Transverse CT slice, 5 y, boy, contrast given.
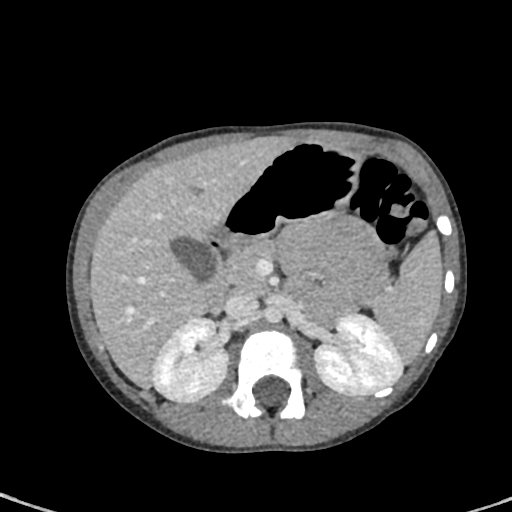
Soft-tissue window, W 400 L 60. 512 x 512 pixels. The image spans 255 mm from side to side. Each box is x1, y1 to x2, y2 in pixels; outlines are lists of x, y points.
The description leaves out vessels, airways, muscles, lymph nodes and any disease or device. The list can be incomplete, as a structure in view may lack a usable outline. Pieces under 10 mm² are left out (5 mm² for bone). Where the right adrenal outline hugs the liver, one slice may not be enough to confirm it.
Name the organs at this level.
Liver, right kidney, gallbladder, duodenum, stomach, pancreas, spinal canal, small intestine, left kidney, large intestine and spleen.
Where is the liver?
Outline [277, 136, 293, 139, 261, 166, 218, 220, 207, 228, 209, 238, 206, 241, 187, 233, 176, 233, 166, 240, 175, 261, 201, 285, 207, 309, 184, 318, 171, 330, 151, 357, 151, 385, 147, 388, 137, 384, 110, 354, 92, 301, 93, 251, 104, 223, 126, 191, 151, 170, 218, 146].
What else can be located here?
- Right kidney: outline [194, 318, 205, 318, 215, 324, 213, 347, 227, 352, 228, 363, 223, 380, 211, 393, 193, 401, 179, 402, 162, 395, 156, 389, 152, 363, 170, 335, 185, 321]
- Gallbladder: x1=168 y1=235 x2=216 y2=281
- Duodenum: x1=206 y1=239 x2=227 y2=315
- Stomach: outline [298, 140, 323, 142, 357, 154, 359, 164, 353, 190, 336, 212, 317, 219, 283, 223, 273, 234, 230, 258, 223, 242, 214, 237, 210, 229, 265, 165]
- Pancreas: x1=226 y1=240 x2=275 y2=297; outline [383, 266, 386, 266, 388, 270, 388, 283, 385, 287, 375, 294, 371, 305, 363, 305, 361, 303, 361, 298, 371, 275, 377, 268]
- Spinal canal: x1=254 y1=376 x2=287 y2=405
- Small intestine: outline [339, 214, 368, 224, 375, 238, 388, 248, 389, 255, 387, 262, 377, 265, 368, 276, 357, 308, 339, 314, 332, 327, 326, 328, 312, 322, 300, 305, 285, 293, 285, 276, 276, 261, 276, 240, 288, 225] with a hole [304, 267, 324, 271, 327, 283, 319, 286, 302, 280, 299, 276]
- Left kidney: outline [345, 314, 359, 314, 371, 319, 389, 337, 403, 366, 401, 376, 393, 384, 369, 395, 352, 396, 332, 389, 320, 378, 314, 363, 314, 352, 319, 346, 329, 344, 344, 351, 351, 351, 360, 344, 355, 336, 336, 328, 338, 318]
- Large intestine: outline [364, 156, 385, 158, 410, 176, 429, 206, 430, 222, 425, 231, 400, 245, 386, 245, 380, 241, 371, 223, 346, 210, 355, 191]
- Spleen: outline [433, 229, 437, 233, 440, 247, 441, 296, 437, 313, 423, 344, 415, 359, 407, 364, 389, 333, 376, 319, 374, 300, 382, 291, 396, 283, 404, 259]
- Skeleton: outline [263, 331, 282, 333, 291, 341, 295, 356, 293, 367, 301, 375, 300, 389, 304, 413, 300, 418, 281, 417, 280, 414, 287, 405, 292, 389, 285, 379, 273, 373, 260, 377, 251, 388, 254, 406, 261, 412, 259, 415, 244, 417, 239, 415, 230, 404, 223, 402, 237, 389, 241, 350, 245, 342, 251, 335]; x1=375 y1=387 x2=391 y2=397; x1=426 y1=334 x2=436 y2=352; x1=437 y1=216 x2=451 y2=234; x1=445 y1=271 x2=453 y2=292
- Outer skin contour: outline [320, 121, 364, 124, 396, 132, 418, 145, 441, 172, 455, 200, 465, 240, 466, 294, 455, 333, 421, 389, 407, 404, 371, 429, 337, 445, 308, 451, 223, 453, 197, 449, 170, 439, 119, 405, 99, 383, 80, 352, 66, 297, 66, 260, 77, 216, 89, 194, 112, 169, 171, 136, 217, 126]